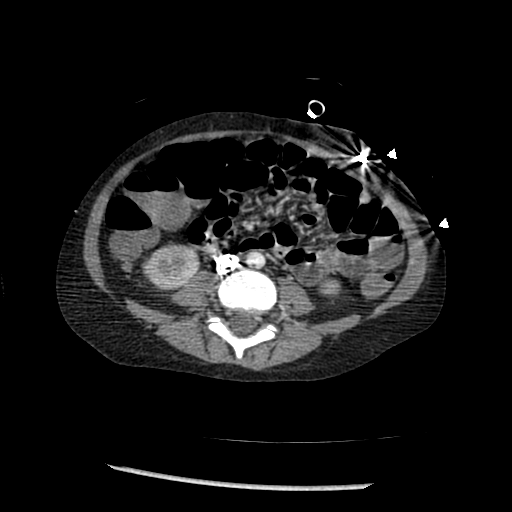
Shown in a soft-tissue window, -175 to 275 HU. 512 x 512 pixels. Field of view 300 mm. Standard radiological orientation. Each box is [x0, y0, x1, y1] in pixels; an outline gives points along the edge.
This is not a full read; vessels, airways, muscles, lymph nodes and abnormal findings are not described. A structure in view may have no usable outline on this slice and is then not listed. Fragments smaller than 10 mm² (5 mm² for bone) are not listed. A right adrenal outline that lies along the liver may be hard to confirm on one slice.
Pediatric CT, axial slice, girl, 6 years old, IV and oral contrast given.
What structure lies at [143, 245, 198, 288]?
Right kidney.
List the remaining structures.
Large intestine: outline 224,136 233,136 244,144 243,158 224,166 217,180 218,191 205,206 194,207 179,230 158,229 158,243 142,250 133,264 131,275 127,277 109,248 111,232 105,225 107,200 120,191 130,172 141,171 147,163 156,160 162,146; [359, 271, 399, 299]
Small intestine: outline 265,136 299,144 313,156 357,179 374,200 392,209 405,246 400,265 390,270 366,271 356,279 328,272 307,286 271,251 256,249 236,253 236,246 244,238 260,234 280,220 296,232 305,250 318,253 334,243 335,236 329,230 325,215 314,227 306,226 298,214 308,200 296,193 270,200 266,197 268,183 243,196 234,220 237,235 227,253 205,250 190,242 186,236 188,224 219,195 220,179 227,166 243,162 247,157 247,145
Left kidney: [319, 278, 341, 294]
Bones: outline 212,317 219,318 219,320 229,332 238,339 251,337 268,325 271,325 275,328 275,331 273,333 274,336 270,339 246,347 243,350 241,357 238,357 233,346 220,335 209,328 209,325 211,323 209,320; [218, 270, 275, 310]
Skin surface: outline 208,112 253,112 278,118 317,120 350,132 409,189 435,227 445,257 445,293 434,320 422,331 374,359 346,373 313,381 231,381 161,368 133,367 105,357 77,335 66,322 58,303 56,268 62,242 78,205 96,179 137,140 167,124